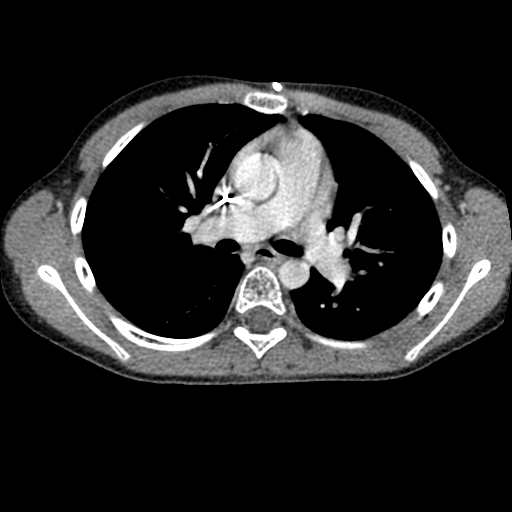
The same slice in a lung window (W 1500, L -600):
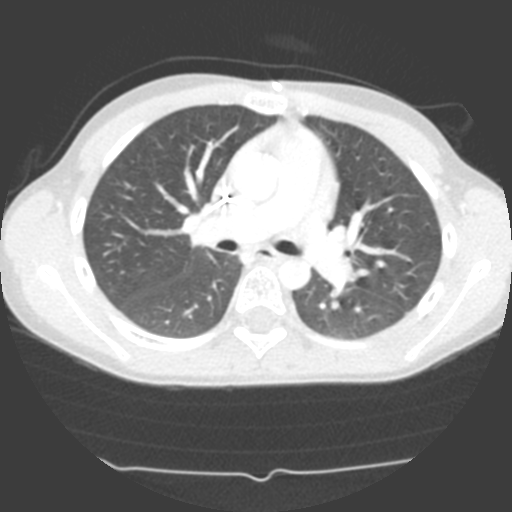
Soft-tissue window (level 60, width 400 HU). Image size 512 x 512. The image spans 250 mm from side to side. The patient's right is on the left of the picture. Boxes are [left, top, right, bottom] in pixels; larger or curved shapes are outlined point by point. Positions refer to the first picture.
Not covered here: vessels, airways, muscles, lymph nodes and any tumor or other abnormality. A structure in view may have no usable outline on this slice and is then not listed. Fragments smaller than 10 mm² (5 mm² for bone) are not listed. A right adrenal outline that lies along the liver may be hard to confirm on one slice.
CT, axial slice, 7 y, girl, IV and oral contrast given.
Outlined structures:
- Right lung: outline 204,103 238,103 263,114 277,114 280,120 235,154 216,185 210,202 183,223 182,230 195,244 213,246 220,240 230,239 239,247 243,272 225,316 217,326 200,335 166,337 138,327 104,297 86,260 81,231 88,198 99,175 128,143 160,116 178,108
- Heart: outline 293,126 313,136 327,155 335,183 331,216 316,232 290,243 232,236 224,228 217,211 220,184 232,156 241,145 268,130
- Vertebral canal: [247, 306, 273, 331]
- Esophagus: [247, 246, 280, 265]
- Left lung: outline 309,114 358,126 388,146 429,195 441,229 441,261 416,306 395,324 360,339 335,338 312,330 298,316 291,296 293,290 309,280 312,270 326,279 333,286 332,294 337,295 356,275 345,251 357,248 368,253 376,251 357,238 362,224 361,211 352,215 346,227 328,228 339,185 322,142 300,121
- Bone: outline 41,265 49,265 57,272 66,291 82,313 103,334 123,349 128,354 127,358 124,359 119,357 112,347 104,339 101,338 84,323 65,296 55,286 52,286 39,276 37,270; [70, 199, 85, 232]; [75, 258, 94, 290]; outline 139,125 141,126 139,130 118,153 108,163 104,165 104,158 113,146 121,137; outline 113,318 121,320 148,334 163,338 188,339 205,335 208,335 209,338 200,344 185,350 159,350 139,345 128,339 116,327 112,319; outline 238,327 245,328 250,334 267,335 276,328 282,328 286,333 283,338 269,347 260,357 257,357 255,352 234,333 234,330; [236, 267, 284, 314]; [245, 92, 286, 113]; outline 482,259 486,259 490,262 490,268 488,272 466,291 447,321 419,349 416,355 412,359 407,359 407,354 426,338 444,318 461,293 472,268 477,262; [410, 162, 437, 197]; [419, 283, 443, 314]; [442, 225, 456, 256]
- Body surface (skin): outline 184,75 353,86 397,100 425,118 466,164 497,187 510,209 510,301 496,327 465,347 398,378 246,385 183,385 130,379 94,365 31,330 1,295 1,217 27,187 63,157 84,127 102,109 136,88